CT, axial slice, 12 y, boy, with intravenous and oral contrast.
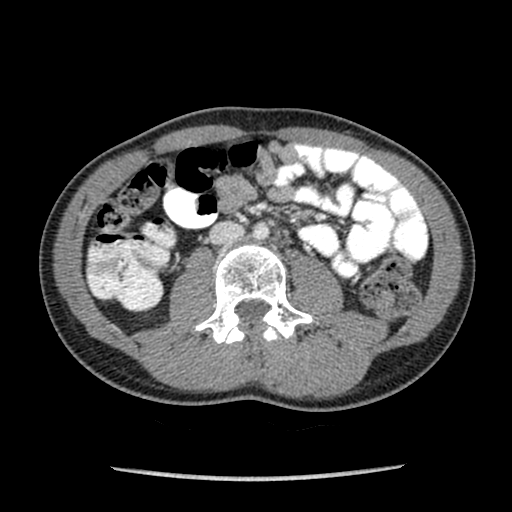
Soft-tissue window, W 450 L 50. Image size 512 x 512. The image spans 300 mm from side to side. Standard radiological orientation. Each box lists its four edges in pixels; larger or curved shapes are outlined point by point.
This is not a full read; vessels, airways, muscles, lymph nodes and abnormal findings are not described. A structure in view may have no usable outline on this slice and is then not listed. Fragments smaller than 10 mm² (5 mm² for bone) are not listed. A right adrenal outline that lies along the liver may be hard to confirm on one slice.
Anatomy:
The small bowel is at outline (248, 139) (286, 140) (347, 150) (370, 158) (397, 179) (418, 203) (429, 236) (425, 257) (412, 263) (403, 254) (388, 250) (361, 263) (356, 273) (346, 280) (331, 267) (329, 259) (300, 239) (296, 232) (303, 226) (329, 224) (343, 247) (352, 221) (304, 203) (275, 204) (266, 195) (232, 213) (220, 213) (217, 220) (205, 228) (186, 229) (174, 224) (164, 210) (162, 198) (174, 177) (179, 151) (190, 146) (226, 147). Large bowel: outline (158, 157) (173, 160) (172, 177) (159, 198) (123, 230) (136, 230) (152, 216) (162, 214) (175, 228) (178, 240) (159, 273) (163, 288) (161, 300) (150, 310) (133, 312) (112, 298) (95, 298) (90, 294) (85, 257) (102, 202) (116, 197) (146, 162); outline (392, 255) (399, 255) (407, 260) (412, 270) (409, 279) (421, 298) (419, 306) (411, 314) (386, 320) (372, 314) (363, 306) (358, 297) (358, 289) (368, 275) (381, 262). Bone at outline (245, 245) (265, 248) (278, 258) (285, 270) (288, 303) (294, 309) (309, 314) (312, 320) (309, 323) (297, 323) (292, 334) (286, 338) (272, 326) (277, 337) (267, 340) (263, 334) (269, 325) (263, 318) (271, 305) (258, 297) (243, 298) (234, 306) (234, 313) (238, 317) (237, 328) (244, 335) (242, 339) (218, 343) (211, 327) (201, 330) (195, 327) (215, 311) (215, 267) (230, 251). Body surface (skin) at outline (219, 106) (306, 108) (351, 120) (411, 151) (452, 192) (465, 215) (473, 241) (473, 290) (455, 337) (440, 358) (411, 384) (383, 399) (338, 411) (300, 411) (252, 400) (176, 405) (137, 397) (109, 385) (85, 368) (64, 345) (48, 315) (38, 268) (42, 233) (57, 198) (86, 164) (113, 146) (172, 118).